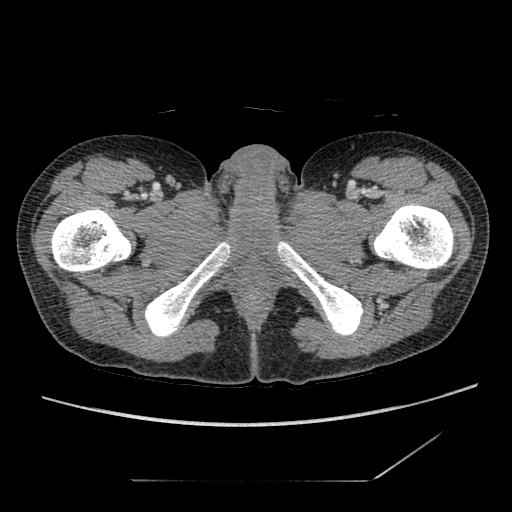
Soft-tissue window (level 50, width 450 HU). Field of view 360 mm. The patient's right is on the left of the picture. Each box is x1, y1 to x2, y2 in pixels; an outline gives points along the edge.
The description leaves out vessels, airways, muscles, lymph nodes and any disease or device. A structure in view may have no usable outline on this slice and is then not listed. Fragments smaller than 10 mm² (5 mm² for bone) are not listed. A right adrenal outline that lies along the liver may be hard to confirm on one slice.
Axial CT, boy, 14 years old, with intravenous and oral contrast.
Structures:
- Right proximal femur: outline [89, 210, 100, 210, 112, 220, 131, 247, 129, 255, 94, 269, 66, 270, 56, 262, 52, 252, 54, 230, 66, 217]
- Left proximal femur: outline [403, 206, 429, 208, 440, 212, 446, 219, 452, 234, 452, 247, 449, 258, 441, 267, 416, 267, 391, 256, 383, 257, 376, 253, 374, 240, 395, 212]
- Other bones: outline [221, 243, 229, 246, 230, 256, 228, 260, 224, 265, 216, 269, 197, 289, 189, 301, 177, 328, 165, 336, 158, 336, 153, 333, 145, 317, 147, 306, 161, 294, 182, 282]; outline [281, 242, 287, 244, 325, 281, 346, 291, 360, 303, 362, 313, 359, 323, 353, 332, 342, 334, 332, 327, 317, 296, 284, 264, 281, 253, 278, 251, 278, 246]
- Outer skin contour: outline [378, 130, 412, 134, 446, 151, 473, 177, 487, 208, 489, 241, 481, 275, 456, 326, 431, 349, 397, 363, 338, 379, 302, 384, 253, 381, 221, 386, 147, 377, 125, 369, 95, 365, 61, 346, 42, 321, 18, 258, 18, 214, 37, 177, 72, 146, 102, 136, 150, 136, 183, 148, 205, 168, 214, 170, 239, 149, 259, 144, 274, 149, 297, 169, 331, 142]